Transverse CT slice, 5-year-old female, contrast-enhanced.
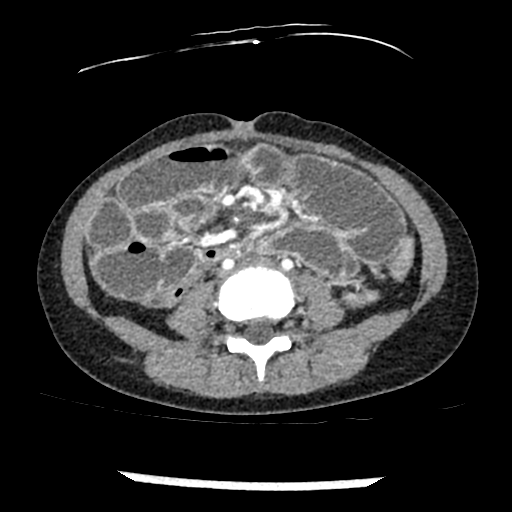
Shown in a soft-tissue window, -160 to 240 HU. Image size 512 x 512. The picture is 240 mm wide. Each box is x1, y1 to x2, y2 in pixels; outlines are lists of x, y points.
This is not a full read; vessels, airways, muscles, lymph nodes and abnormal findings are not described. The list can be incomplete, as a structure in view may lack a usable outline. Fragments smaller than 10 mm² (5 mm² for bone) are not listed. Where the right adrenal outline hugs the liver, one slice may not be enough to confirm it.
Anatomy:
- Small intestine: outline [256, 143, 272, 145, 287, 154, 309, 153, 335, 160, 375, 181, 395, 201, 405, 218, 405, 235, 397, 250, 379, 264, 361, 261, 359, 271, 346, 280, 327, 277, 290, 255, 239, 253, 197, 263, 177, 282, 134, 301, 110, 295, 98, 285, 90, 269, 92, 251, 85, 227, 97, 205, 115, 194, 125, 174, 155, 156, 179, 148, 214, 145, 239, 153]; 75.2 cm²
- Large intestine: outline [204, 263, 207, 264, 205, 269, 174, 304, 168, 307, 149, 307, 140, 304, 140, 301, 142, 299, 179, 283, 195, 267]; outline [367, 289, 373, 289, 379, 292, 379, 297, 374, 303, 363, 307, 353, 308, 345, 305, 340, 301, 340, 298, 345, 292, 358, 292]; outline [409, 236, 413, 239, 413, 259, 407, 275, 402, 282, 398, 282, 389, 274, 387, 265, 396, 256, 402, 247, 404, 241]; 5.0 cm²
- Bones: outline [257, 268, 271, 273, 278, 272, 289, 281, 293, 293, 293, 305, 290, 310, 279, 318, 263, 315, 234, 320, 226, 317, 215, 305, 219, 301, 220, 289, 230, 278, 240, 272]; outline [280, 336, 287, 336, 291, 345, 286, 350, 276, 350, 272, 353, 266, 360, 264, 374, 261, 380, 258, 378, 256, 365, 253, 359, 245, 352, 231, 352, 227, 346, 228, 337, 244, 338, 251, 344, 259, 346, 265, 345, 272, 338]
- Skin surface: outline [270, 112, 285, 112, 325, 122, 354, 134, 408, 168, 448, 204, 470, 240, 478, 278, 474, 312, 459, 345, 438, 368, 402, 388, 348, 403, 281, 415, 218, 415, 185, 411, 131, 397, 98, 382, 63, 351, 50, 328, 40, 299, 37, 277, 40, 249, 59, 208, 95, 169, 165, 122, 189, 114, 250, 118]